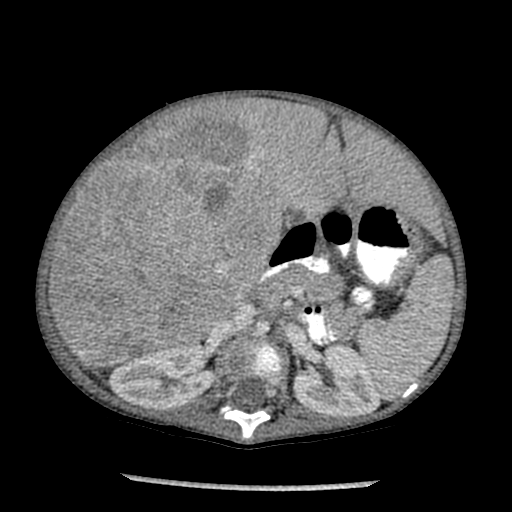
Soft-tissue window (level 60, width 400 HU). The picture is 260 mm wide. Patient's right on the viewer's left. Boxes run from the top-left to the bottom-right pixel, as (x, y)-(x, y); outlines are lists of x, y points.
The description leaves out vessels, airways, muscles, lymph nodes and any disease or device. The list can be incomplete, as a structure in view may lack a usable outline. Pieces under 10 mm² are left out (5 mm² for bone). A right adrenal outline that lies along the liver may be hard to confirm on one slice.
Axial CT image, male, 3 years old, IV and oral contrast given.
Structures:
- Spinal canal: (236, 377)-(267, 409)
- Liver: outline (230, 96) (261, 96) (299, 102) (357, 120) (381, 134) (409, 159) (425, 181) (439, 212) (446, 245) (443, 246) (408, 212) (388, 200) (371, 200) (313, 215) (295, 208) (288, 213) (289, 224) (250, 290) (227, 317) (199, 341) (148, 351) (104, 368) (84, 365) (62, 336) (48, 297) (56, 243) (72, 204) (95, 171) (151, 123) (190, 104)
- Gallbladder: (291, 210)-(305, 223)
- Spleen: outline (437, 252) (446, 253) (453, 268) (453, 306) (446, 340) (427, 371) (398, 396) (386, 400) (381, 396) (370, 365) (359, 348) (360, 325) (367, 318) (392, 314) (400, 305) (413, 272)
- Stomach: outline (374, 204) (388, 205) (397, 211) (411, 245) (409, 256) (396, 271) (391, 285) (387, 288) (378, 287) (366, 280) (358, 269) (355, 256) (358, 216) (365, 207)
- Pancreas: outline (297, 266) (304, 266) (334, 276) (344, 283) (345, 291) (336, 309) (300, 292) (292, 293) (276, 300) (260, 300) (261, 285) (267, 279) (284, 270)
- Duodenum: outline (308, 221) (313, 222) (316, 226) (319, 247) (321, 252) (331, 263) (330, 271) (326, 273) (311, 269) (303, 263) (295, 263) (265, 275) (266, 262) (286, 232) (294, 224)
- Small intestine: outline (360, 283) (369, 286) (373, 290) (374, 306) (358, 322) (352, 341) (350, 343) (338, 341) (326, 344) (313, 342) (306, 332) (306, 325) (299, 324) (296, 320) (295, 313) (299, 304) (308, 299) (332, 310) (339, 310) (346, 304) (356, 285)
- Right kidney: outline (189, 344) (202, 346) (206, 355) (204, 366) (213, 372) (214, 381) (204, 392) (184, 405) (170, 409) (146, 408) (125, 400) (110, 387) (109, 377) (121, 364)
- Left kidney: outline (334, 344) (353, 349) (364, 360) (380, 397) (379, 404) (373, 410) (352, 415) (318, 413) (309, 410) (297, 399) (293, 390) (297, 373) (303, 367) (317, 364) (324, 359) (325, 350)
- Skeleton: outline (226, 407) (230, 410) (238, 410) (246, 414) (253, 414) (258, 411) (263, 411) (269, 416) (269, 418) (260, 422) (254, 428) (249, 437) (244, 437) (242, 427) (236, 421) (232, 419) (226, 419) (224, 417) (225, 412) (222, 411) (222, 409); (258, 347)-(279, 370); (403, 384)-(417, 396)
- Outer skin contour: outline (240, 89) (280, 90) (315, 96) (373, 120) (402, 141) (422, 162) (453, 214) (466, 276) (465, 314) (459, 340) (433, 383) (409, 405) (386, 419) (336, 433) (260, 444) (234, 443) (141, 421) (101, 406) (65, 376) (44, 343) (35, 304) (38, 263) (56, 210) (81, 171) (113, 139) (162, 106) (198, 94)